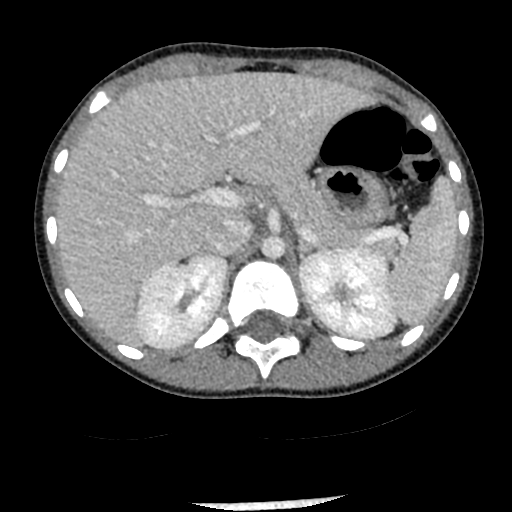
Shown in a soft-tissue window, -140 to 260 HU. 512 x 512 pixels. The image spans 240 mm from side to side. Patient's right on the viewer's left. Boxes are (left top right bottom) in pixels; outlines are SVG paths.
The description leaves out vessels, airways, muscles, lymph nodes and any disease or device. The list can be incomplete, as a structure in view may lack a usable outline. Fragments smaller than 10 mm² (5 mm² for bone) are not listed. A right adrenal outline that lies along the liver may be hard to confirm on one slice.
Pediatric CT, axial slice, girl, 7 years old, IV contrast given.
Outlined structures:
- Liver: outline M252 71L332 78L354 86L376 100L339 114L320 137L309 168L293 179L274 183L270 194L255 202L251 236L235 253L226 256L201 251L152 267L141 281L134 304L135 326L143 347L125 345L108 334L86 312L68 281L60 256L58 197L76 142L97 113L118 95L138 84L169 77Z
- Right kidney: outline M202 254L220 255L227 261L225 283L214 315L198 335L182 345L158 348L147 344L137 322L138 299L147 276L168 262L177 260L184 264Z
- Spinal canal: (245 308 282 342)
- Pancreas: outline M307 173L326 205L346 227L373 228L363 240L367 246L390 236L398 240V251L390 263L379 252L365 246L324 247L311 230L291 223L273 187L277 184L292 182Z
- Left adrenal gland: (297 239 315 259)
- Left kidney: outline M352 248L372 250L388 266L390 297L397 319L393 329L379 338L359 339L331 329L313 312L302 289L299 269L305 257L319 251Z
- Stomach: outline M327 167H356L372 174L382 185L387 197L388 212L384 220L367 226H351L345 223L327 202L316 179L317 171Z
- Large intestine: outline M379 103L394 107L412 125L431 137L442 166L434 180L424 184H404L357 165H324L320 162L318 150L331 126L358 108Z
- Spleen: outline M440 175H445L449 181L456 212L453 262L431 312L420 323L404 327L392 294V265L406 248L412 220L419 209L431 200L432 188Z
- Bones: (46 217 56 243); (54 150 67 172); (64 288 83 316); (89 91 109 112); (117 344 143 359); outline M218 317L225 320L228 325L227 331L212 343L202 348L195 347L194 345L198 338L212 326Z; outline M256 261L275 264L286 273L295 292L297 309L291 316H286L272 309H255L241 320L242 323L236 326L227 307L234 282L238 273L245 266Z; outline M243 335H246L261 344L269 343L278 337L287 338L293 336L298 341L299 348L296 353L281 357L275 361L271 366L267 376L263 377L257 363L251 357L242 355L236 351L235 345Z; (332 336 363 350); (401 325 423 345); (421 114 436 131); (444 273 458 299); (448 161 461 181); (458 210 469 234)
- Skin surface: outline M186 42L265 47L318 46L354 52L400 76L423 94L445 119L475 176L482 206L483 247L477 280L467 305L445 338L421 360L377 385L346 395L315 398L186 397L152 387L111 364L86 345L62 318L42 277L34 237L36 191L46 153L74 108L104 77L142 54Z